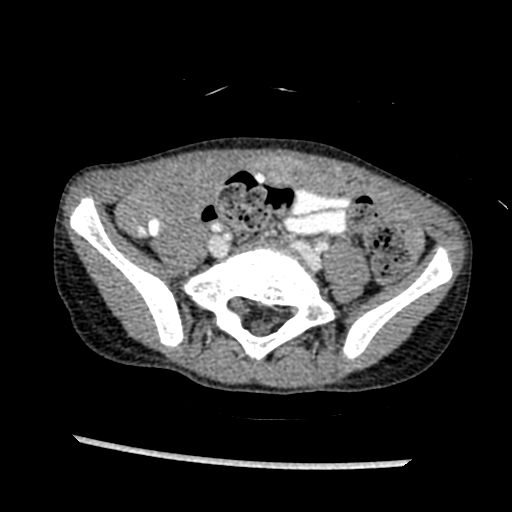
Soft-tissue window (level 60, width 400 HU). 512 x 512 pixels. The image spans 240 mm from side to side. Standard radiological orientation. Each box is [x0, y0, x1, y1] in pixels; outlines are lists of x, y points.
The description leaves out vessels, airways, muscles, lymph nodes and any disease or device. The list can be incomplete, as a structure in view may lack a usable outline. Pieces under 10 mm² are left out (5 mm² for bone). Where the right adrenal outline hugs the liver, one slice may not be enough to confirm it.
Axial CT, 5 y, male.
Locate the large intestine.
Outline 236,162 317,169 349,176 387,192 412,213 423,230 423,246 417,263 397,281 388,284 378,281 366,252 352,234 349,222 351,196 344,191 320,191 305,185 298,185 292,191 281,229 270,238 213,235 196,223 181,221 149,239 139,239 118,225 116,208 122,197 138,184 171,172.
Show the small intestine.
Outline 301,187 319,195 333,196 346,194 350,196 345,213 345,230 340,233 325,233 314,237 288,232 283,222 296,198 295,191.
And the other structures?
Bones: outline 84,198 91,198 93,201 103,230 113,246 131,263 162,281 171,292 183,335 176,345 170,346 161,342 155,320 142,295 113,263 71,226 71,216; outline 260,248 269,248 294,259 316,285 334,317 310,326 257,359 246,353 238,340 217,324 216,314 194,300 184,286 191,278 213,266 with a hole 237,295 269,305 295,305 299,311 276,332 256,337 241,326 238,316 226,306 226,302; outline 440,247 446,251 452,272 451,277 397,311 373,335 362,352 353,358 349,358 344,353 343,348 353,324 365,313 407,289 423,273
Skin surface: outline 226,137 301,139 339,148 428,192 461,217 472,246 469,292 451,341 428,368 400,383 368,391 236,393 206,387 170,371 116,363 97,354 82,341 60,297 53,270 55,217 68,182 89,166 132,160 194,142